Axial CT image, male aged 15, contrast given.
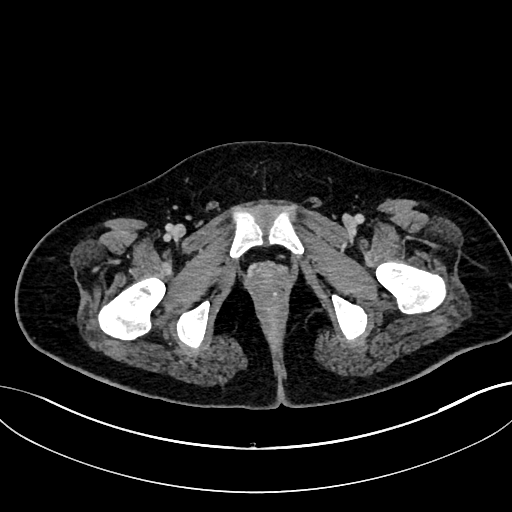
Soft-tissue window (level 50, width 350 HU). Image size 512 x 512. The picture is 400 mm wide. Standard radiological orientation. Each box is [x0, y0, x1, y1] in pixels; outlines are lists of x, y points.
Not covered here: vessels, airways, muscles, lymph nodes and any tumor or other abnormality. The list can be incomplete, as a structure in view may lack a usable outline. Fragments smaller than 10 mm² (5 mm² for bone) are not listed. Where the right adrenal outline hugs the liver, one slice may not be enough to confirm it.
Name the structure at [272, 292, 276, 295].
Rectum.
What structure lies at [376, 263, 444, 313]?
Left proximal femur.
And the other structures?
- Right proximal femur: outline 153,278 163,284 164,293 149,312 149,330 133,339 122,339 107,333 99,322 100,311 132,286
- Other bones: [177, 301, 209, 347]; [230, 213, 262, 257]; outline 283,213 287,216 294,233 302,245 302,253 294,253 281,243 270,242 270,231 274,225 274,222; [332, 295, 366, 339]
- Skin surface: outline 252,141 291,142 322,148 366,166 431,184 476,208 510,249 511,336 466,351 413,381 374,395 317,407 280,406 271,409 191,407 144,397 72,369 28,341 16,317 16,284 28,255 46,233 77,212 143,184 198,152 221,144